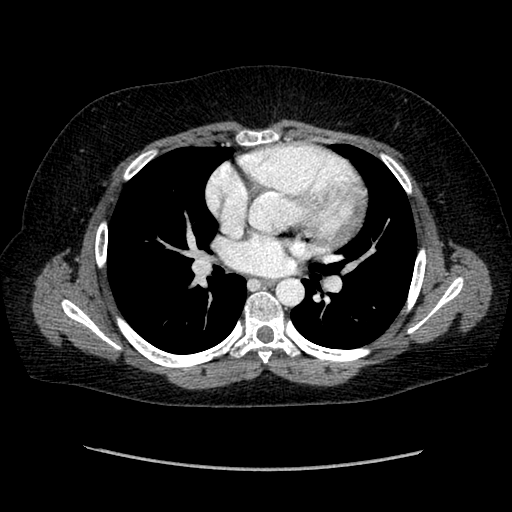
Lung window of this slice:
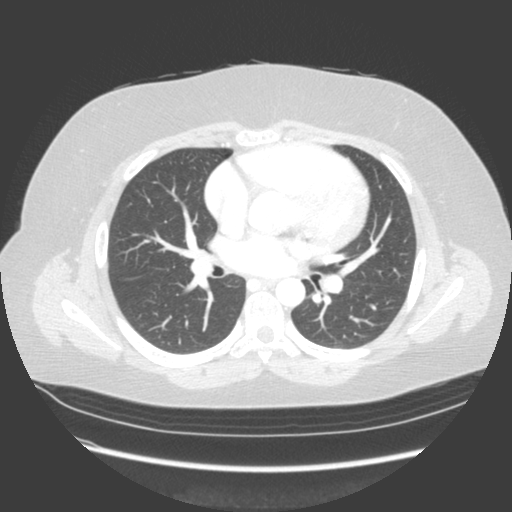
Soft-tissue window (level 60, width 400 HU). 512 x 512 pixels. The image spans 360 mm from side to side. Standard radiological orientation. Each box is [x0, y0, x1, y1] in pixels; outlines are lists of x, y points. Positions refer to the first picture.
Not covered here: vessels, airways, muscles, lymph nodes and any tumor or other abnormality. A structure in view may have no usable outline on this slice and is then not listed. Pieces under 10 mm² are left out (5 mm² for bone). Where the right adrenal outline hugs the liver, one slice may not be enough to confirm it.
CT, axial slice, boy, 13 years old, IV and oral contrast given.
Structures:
[{"structure": "right lung", "location": ["outline 179,148 229,148 232,151 213,169 203,187 203,201 217,229 207,246 201,248 192,228 196,221 190,220 184,207 186,247 172,245 157,234 152,239 159,242 163,250 191,259 189,268 193,276 185,289 188,291 198,286 207,292 203,330 208,324 208,312 214,300 208,283 209,278 216,277 212,274 214,269 218,267 225,276 234,274 245,281 245,299 231,330 216,344 191,353 173,353 145,339 120,310 108,276 110,223 124,188 147,164"]},
{"structure": "heart", "location": ["outline 282,142 302,142 335,152 353,166 366,190 365,212 353,236 333,251 298,263 267,261 242,248 217,221 205,195 209,177 225,161 252,148"]},
{"structure": "vertebral canal", "location": ["[256, 325, 273, 342]"]},
{"structure": "esophagus", "location": ["[260, 279, 276, 287]"]},
{"structure": "left lung", "location": ["outline 339,144 370,154 393,175 405,193 415,230 415,258 403,304 374,339 348,348 328,347 311,341 297,329 291,316 306,297 304,282 313,284 311,278 315,274 318,278 310,297 316,304 323,304 320,321 332,301 331,295 342,290 343,278 378,250 376,245 390,222 388,216 377,237 369,238 371,245 354,259 346,261 337,272 323,273 312,269 346,260 341,250 360,233 368,214 370,193 366,181 350,159 335,149"]},
{"structure": "bone", "location": ["outline 64,300 71,302 80,309 107,338 120,348 115,348 102,339 86,325 71,318 64,311 62,306 62,302", "[95, 224, 107, 265]", "outline 259,292 265,292 277,301 284,327 291,322 296,331 313,344 330,349 364,349 368,352 349,361 322,360 303,350 284,329 283,334 295,347 297,355 287,353 281,347 264,345 251,348 236,357 231,353 233,347 230,346 225,352 214,355 207,361 186,367 168,367 139,352 118,324 118,319 122,320 146,342 169,354 196,354 222,342 238,322 242,327 235,341 239,341 246,333 247,301 with a hole 262,325 268,325 273,330 274,338 267,344 256,337 256,331", "outline 148,152 152,152 154,154 153,157 128,179 125,179 124,175 128,167 138,157", "[240, 131, 278, 145]", "[258, 351, 271, 362]", "outline 382,155 387,156 393,160 407,176 411,186 410,193 407,192 382,159", "outline 422,250 424,251 426,261 423,279 417,297 413,305 409,309 408,295 410,285 412,282 416,259", "outline 458,278 461,278 462,280 462,286 458,293 439,307 415,330 409,333 408,330 424,319 430,313 441,299 446,290 454,280"]},
{"structure": "body surface (skin)", "location": ["outline 258,65 293,66 396,84 430,102 463,137 489,176 510,225 510,294 486,362 472,371 380,399 282,407 159,405 34,377 24,363 2,298 0,252 20,227 30,183 58,134 81,109 111,92 193,78 227,68"]}]